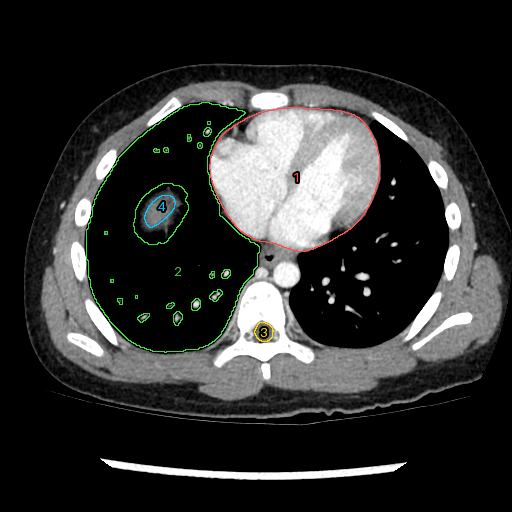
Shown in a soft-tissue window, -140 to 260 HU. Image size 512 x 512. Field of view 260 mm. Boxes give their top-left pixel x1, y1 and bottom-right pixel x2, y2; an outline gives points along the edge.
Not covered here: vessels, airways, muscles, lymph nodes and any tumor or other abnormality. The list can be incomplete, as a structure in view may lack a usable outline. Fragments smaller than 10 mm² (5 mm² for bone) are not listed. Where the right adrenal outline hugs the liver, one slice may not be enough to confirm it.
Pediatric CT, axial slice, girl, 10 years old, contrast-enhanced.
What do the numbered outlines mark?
1: heart
2: right lung
3: vertebral canal
4: liver
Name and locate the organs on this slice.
| Organ or tissue | Where |
|---|---|
| Vertebral canal | x1=254 y1=322 x2=273 y2=341 |
| Right lung | outline [201, 102, 245, 112, 215, 138, 207, 157, 207, 171, 211, 189, 219, 203, 219, 214, 259, 246, 257, 266, 240, 289, 231, 315, 214, 341, 198, 349, 152, 351, 128, 340, 96, 302, 88, 277, 86, 229, 94, 199, 118, 157, 138, 137, 179, 108] with a hole [163, 183, 178, 185, 184, 190, 188, 209, 165, 242, 149, 244, 134, 231, 135, 210, 147, 193] |
| Left lung | outline [373, 122, 402, 140, 425, 165, 441, 197, 447, 225, 447, 248, 441, 273, 431, 294, 400, 331, 379, 343, 363, 347, 330, 345, 314, 339, 304, 330, 290, 306, 290, 293, 302, 277, 299, 256, 348, 233, 366, 216, 374, 201, 382, 179, 382, 158, 371, 127] with a hole [358, 271, 366, 271, 372, 277, 367, 282, 372, 290, 367, 298, 361, 293, 361, 282, 352, 276] with a hole [327, 289, 336, 293, 336, 301, 331, 305, 325, 294] with a hole [345, 303, 352, 306, 362, 317, 345, 312, 343, 310] |
| Heart | outline [286, 107, 333, 109, 354, 114, 368, 127, 379, 155, 377, 186, 361, 218, 344, 233, 305, 251, 259, 241, 240, 231, 222, 207, 210, 177, 212, 151, 226, 130, 258, 112] |
| Esophagus | x1=260 y1=246 x2=284 y2=269 |
| Liver | x1=144 y1=195 x2=175 y2=227 |
| Bone | outline [69, 333, 79, 333, 87, 336, 102, 349, 102, 354, 98, 356, 71, 342, 67, 337]; x1=70 y1=241 x2=85 y2=279; x1=74 y1=198 x2=90 y2=225; outline [88, 299, 96, 306, 110, 325, 116, 337, 117, 342, 115, 344, 112, 343, 98, 329, 89, 316, 85, 307, 85, 302]; x1=96 y1=150 x2=116 y2=179; outline [172, 98, 175, 98, 180, 105, 159, 120, 148, 125, 149, 120]; outline [260, 281, 271, 284, 281, 296, 285, 316, 283, 325, 285, 335, 289, 340, 309, 349, 313, 354, 312, 360, 307, 363, 288, 352, 276, 353, 264, 362, 269, 365, 270, 370, 270, 376, 267, 379, 264, 378, 261, 371, 264, 362, 247, 354, 236, 355, 220, 366, 214, 363, 224, 350, 239, 339, 240, 329, 237, 324, 239, 304, 247, 288] with a hole [261, 319, 270, 323, 279, 333, 280, 336, 275, 342, 255, 343, 247, 341, 243, 337, 244, 333]; x1=252 y1=92 x2=287 y2=109; outline [374, 112, 381, 114, 392, 121, 401, 129, 407, 138, 403, 139, 386, 127, 375, 118, 373, 115]; outline [437, 292, 439, 292, 441, 296, 435, 311, 417, 333, 409, 339, 406, 339, 405, 338, 417, 315, 429, 299]; outline [462, 312, 469, 312, 472, 315, 472, 318, 469, 323, 456, 324, 450, 326, 436, 334, 417, 349, 414, 349, 412, 347, 416, 342, 430, 334, 447, 318]; x1=428 y1=161 x2=447 y2=188; x1=444 y1=245 x2=460 y2=280; x1=445 y1=203 x2=461 y2=229 |
| Body surface (skin) | outline [211, 63, 326, 64, 356, 68, 413, 86, 436, 99, 453, 115, 473, 145, 510, 220, 510, 300, 493, 349, 476, 378, 417, 401, 360, 413, 217, 421, 161, 416, 117, 407, 66, 387, 48, 372, 32, 347, 26, 327, 24, 261, 34, 215, 65, 145, 84, 118, 118, 91, 165, 70] |